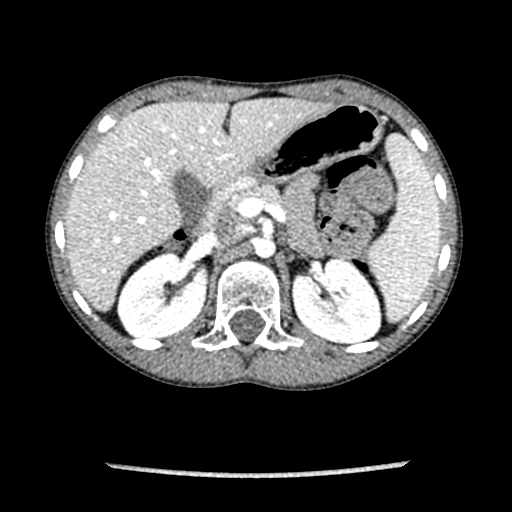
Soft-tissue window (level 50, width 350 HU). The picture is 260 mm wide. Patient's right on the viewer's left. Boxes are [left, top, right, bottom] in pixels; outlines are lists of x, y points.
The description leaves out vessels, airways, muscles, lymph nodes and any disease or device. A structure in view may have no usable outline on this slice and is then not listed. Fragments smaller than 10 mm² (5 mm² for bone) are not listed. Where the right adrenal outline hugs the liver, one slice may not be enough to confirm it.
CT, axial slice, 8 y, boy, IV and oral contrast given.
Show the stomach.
Outline 340,102 357,102 382,116 384,133 376,147 339,157 283,182 261,181 254,176 254,166 275,144 320,111; area 15.3 cm².
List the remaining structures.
Liver: outline 254,99 315,100 327,104 286,132 223,186 210,185 189,167 176,164 170,173 170,185 177,222 129,263 117,279 112,299 105,308 93,305 78,283 70,263 66,216 76,183 98,145 126,117 149,105 227,104; area 59.3 cm²
Right kidney: outline 167,255 175,256 182,266 193,268 178,281 165,285 165,299 170,300 184,289 201,269 205,275 203,302 197,315 181,329 156,337 135,336 120,320 120,294 126,282 138,269; area 13.1 cm²
Large bowel: outline 178,230 183,230 188,239 188,244 184,252 177,253 163,251 157,253 148,261 141,264 141,261 155,247; outline 359,155 371,155 377,159 390,174 397,192 393,206 375,219 375,230 364,254 366,273 327,246 317,221 325,173 332,164; area 17.4 cm²
Gallbladder: outline 178,168 187,169 195,179 209,187 214,193 210,205 197,216 187,216 180,207 173,184 174,172; area 3.5 cm²
Duodenum: outline 246,174 251,174 255,179 256,183 238,191 227,200 219,214 216,223 212,228 205,231 197,230 196,226 198,220 213,206 218,191 222,188 229,186; area 2.5 cm²
Vertebral canal: outline 242,310 253,310 257,312 264,321 264,326 260,332 249,340 241,339 235,333 230,325 231,317 236,312
Pancreas: outline 262,184 269,184 277,190 279,195 279,203 274,204 266,198 255,194 245,197 236,203 233,203 235,197 240,193 252,187; area 1.3 cm²
Small bowel: outline 307,174 315,174 317,177 317,183 313,189 314,220 319,239 325,250 324,255 311,258 301,255 290,243 286,231 287,215 283,208 283,190 285,186; area 6.3 cm²
Left kidney: outline 333,259 351,265 376,298 379,326 366,339 325,339 312,331 300,318 294,295 296,278; area 14.1 cm²
Spleen: outline 391,133 405,137 422,158 433,185 439,224 437,250 428,279 412,307 395,323 390,323 386,316 380,289 366,262 368,251 390,222 400,196 400,186 386,153 386,139; area 20.9 cm²
Bone: [55, 222, 64, 247]; [69, 156, 82, 178]; [73, 291, 90, 313]; [98, 115, 115, 131]; [133, 337, 160, 349]; outline 242,262 264,266 274,275 278,286 279,326 285,334 302,340 302,344 288,345 284,349 270,349 256,343 256,338 266,322 252,307 235,311 228,320 229,328 237,341 235,344 217,350 195,347 192,344 193,340 207,335 214,327 218,285 223,273; [347, 342, 377, 352]; [408, 302, 426, 323]; [411, 129, 427, 150]; [433, 174, 446, 199]; [438, 245, 450, 269]
Body surface (skin): outline 325,74 361,78 395,95 425,124 447,161 461,210 461,258 449,296 430,326 405,350 376,369 340,385 308,391 280,390 253,384 204,388 171,385 131,369 101,348 77,324 60,299 48,265 45,243 46,212 54,181 68,151 87,124 117,97 161,78 196,75 262,82